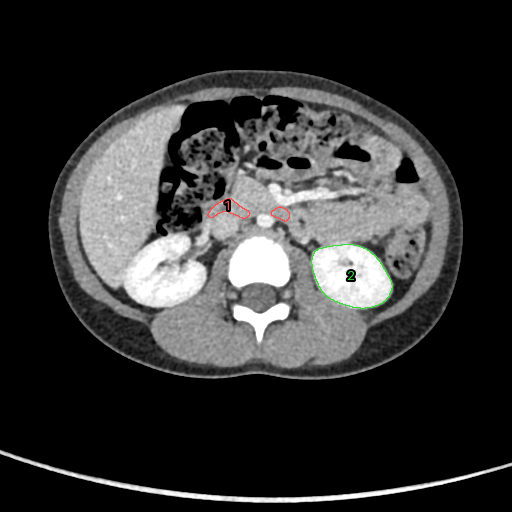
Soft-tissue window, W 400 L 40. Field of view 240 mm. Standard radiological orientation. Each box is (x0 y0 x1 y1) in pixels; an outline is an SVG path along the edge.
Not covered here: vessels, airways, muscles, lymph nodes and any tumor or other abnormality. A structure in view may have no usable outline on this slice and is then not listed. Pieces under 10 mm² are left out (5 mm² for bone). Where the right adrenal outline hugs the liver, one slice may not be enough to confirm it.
Axial CT image, 5-year-old girl, contrast given.
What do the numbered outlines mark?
1: duodenum
2: left kidney
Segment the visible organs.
[{"structure": "spinal canal", "location": ["(242 283 274 311)"]},
{"structure": "liver", "location": ["outline M175 106L183 108L163 144L148 235L127 260L119 285L111 286L92 265L82 241L79 210L86 176L99 154L121 133L143 118Z"]},
{"structure": "pancreas", "location": ["(234 176 275 211)"]},
{"structure": "duodenum", "location": ["outline M227 198H231L240 206L248 210L250 213L249 215L245 218H242L227 211L220 212L213 217H209L207 215L210 209L215 204Z", "(270 206 289 221)"]},
{"structure": "small intestine", "location": ["outline M359 125L385 136L414 161L429 199V217L423 223L402 225L376 239L333 243H317L308 237L296 240L288 229L292 206L361 198L367 194L365 190L357 186L333 188L304 179L267 180L254 174V158L259 154L281 160L294 155L313 156L347 139Z"]},
{"structure": "large intestine", "location": ["outline M246 93L284 94L318 111H342L353 120L354 128L343 139L319 151L310 154L292 152L282 158L267 152L257 153L247 143L227 192L206 208L197 229L155 234L152 224L164 152L186 107L198 100Z", "(385 226 426 278)"]},
{"structure": "right kidney", "location": ["outline M170 234H184L190 238L189 246L177 258L176 263L181 266L193 260L201 262L206 269L204 283L191 297L172 305L151 307L138 303L124 287V273L141 249L154 240Z"]},
{"structure": "left kidney", "location": ["outline M341 244L366 248L380 261L392 284L385 301L372 307H352L330 299L321 291L312 270V255L318 248Z"]},
{"structure": "skeleton", "location": ["(228 236 289 287)", "outline M281 303L285 304L288 307L287 315L283 319H275L269 322L264 328L262 337L259 341L256 337V331L254 327L249 322L244 320H238L234 317V307L237 305L249 308L252 311L260 314L267 311L271 307Z"]},
{"structure": "outer skin contour", "location": ["outline M236 69L312 74L358 90L405 117L429 140L446 163L459 195L463 224L457 278L449 301L433 327L397 357L366 371L327 379L271 375L189 377L154 369L116 352L83 325L67 302L52 261L48 217L56 181L70 156L100 123L131 102L193 76Z"]}]